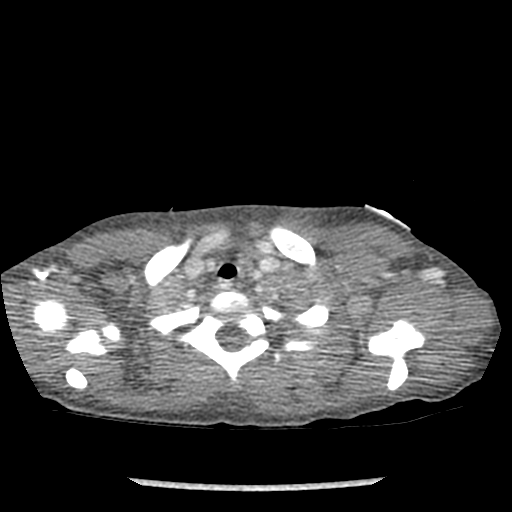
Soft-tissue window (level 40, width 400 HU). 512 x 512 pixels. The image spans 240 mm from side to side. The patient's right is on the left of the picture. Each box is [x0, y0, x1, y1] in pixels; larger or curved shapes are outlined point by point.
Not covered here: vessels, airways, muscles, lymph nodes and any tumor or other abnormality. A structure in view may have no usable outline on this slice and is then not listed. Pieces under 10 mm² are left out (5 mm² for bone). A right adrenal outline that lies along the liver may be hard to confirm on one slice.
Axial CT image, 4 y, male, IV contrast given.
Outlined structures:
- Esophagus: [215, 279, 239, 293]
- Vertebral canal: outline 228,324 238,324 247,332 247,340 244,346 236,351 225,350 216,339 217,331
- Bone: outline 49,300 61,304 65,311 65,314 68,316 65,319 66,320 64,322 64,325 60,329 55,329 53,331 43,330 34,321 34,310 35,307 39,305 38,302 45,302; outline 87,330 95,331 100,339 98,342 104,347 106,350 105,352 100,354 91,354 88,352 72,353 66,348 69,342 76,337 80,332; [66, 368, 87, 388]; [102, 324, 119, 340]; outline 187,241 189,241 188,247 175,267 155,285 151,285 146,279 145,269 146,265 152,257 166,247 177,247 184,244; outline 184,306 197,307 199,309 198,316 193,322 179,325 165,334 151,325 150,322 154,318 165,314 186,310 187,308; outline 207,315 221,321 222,325 216,330 214,337 220,347 227,352 237,352 258,339 263,339 268,344 267,348 259,355 239,367 234,379 215,360 196,349 190,343 181,339 182,336 198,326; outline 220,293 241,294 245,297 247,304 238,304 234,307 230,307 228,311 217,310 211,304 212,300; [239, 314, 264, 336]; [262, 306, 281, 320]; outline 275,228 282,228 288,230 303,238 311,246 314,252 315,259 313,265 309,263 302,263 296,261 284,255 278,249 271,238 271,232; [286, 341, 311, 350]; outline 315,305 322,305 327,309 327,319 322,325 308,327 300,323 296,319 300,314; outline 398,320 403,320 410,324 424,339 419,347 404,352 402,359 407,368 407,377 399,386 392,390 387,386 387,383 394,359 389,355 372,353 369,350 369,342 371,337 386,332 393,326 393,323
- Body surface (skin): outline 239,204 368,206 398,219 420,239 456,263 490,298 498,319 498,331 479,376 455,395 440,401 406,402 356,418 289,429 175,427 89,417 60,406 38,388 21,357 1,303 2,272 110,216